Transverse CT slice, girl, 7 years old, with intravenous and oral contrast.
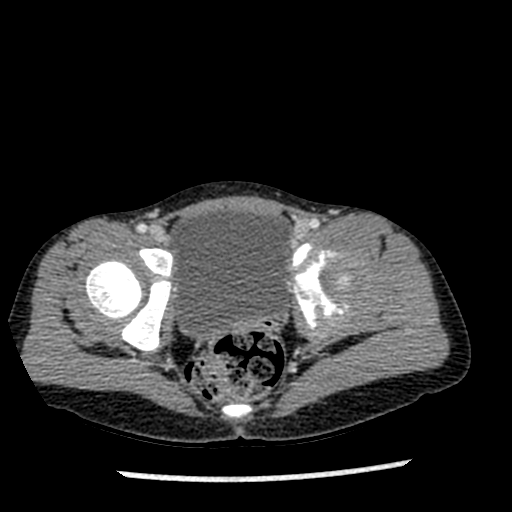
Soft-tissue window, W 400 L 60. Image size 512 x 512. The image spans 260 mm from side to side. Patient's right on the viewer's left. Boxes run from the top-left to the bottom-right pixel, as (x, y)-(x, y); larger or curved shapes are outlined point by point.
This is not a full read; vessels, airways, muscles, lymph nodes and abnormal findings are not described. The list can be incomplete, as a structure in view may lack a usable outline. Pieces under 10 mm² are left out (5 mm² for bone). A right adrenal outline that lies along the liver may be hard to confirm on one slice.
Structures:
Right femoral head: (87, 262)-(140, 317)
Urinary bladder: outline (225, 209) (256, 211) (280, 218) (286, 224) (289, 237) (287, 307) (281, 313) (257, 315) (215, 333) (195, 335) (184, 330) (178, 317) (174, 232) (186, 220)
Rectum: outline (238, 327) (267, 329) (280, 338) (285, 352) (283, 375) (275, 389) (260, 399) (219, 405) (209, 403) (185, 382) (181, 369) (209, 340)
Left femoral head: (336, 275)-(350, 290)
Other bones: outline (162, 280) (169, 282) (170, 287) (165, 309) (160, 320) (158, 344) (153, 349) (143, 350) (125, 340) (122, 337) (122, 330) (147, 304) (152, 285) (155, 282); (139, 248)-(172, 276); (223, 404)-(251, 416); (293, 243)-(311, 266); outline (322, 251) (325, 256) (323, 259) (324, 264) (318, 272) (317, 279) (321, 291) (333, 304) (335, 304) (336, 308) (342, 311) (342, 313) (333, 311) (330, 315) (326, 316) (324, 314) (324, 308) (322, 305) (317, 303) (314, 306) (315, 317) (313, 320) (316, 324) (312, 328) (307, 322) (296, 296) (297, 293) (294, 290) (294, 287) (296, 287) (298, 284) (295, 277) (297, 274) (304, 272) (312, 262) (318, 262) (318, 256)
Outer skin contour: outline (220, 181) (256, 182) (319, 202) (362, 208) (393, 221) (414, 235) (437, 262) (463, 317) (470, 344) (470, 360) (464, 376) (447, 389) (370, 421) (325, 435) (290, 441) (160, 441) (92, 423) (49, 403) (24, 364) (11, 326) (14, 297) (35, 253) (60, 230) (85, 218) (139, 208) (189, 187)